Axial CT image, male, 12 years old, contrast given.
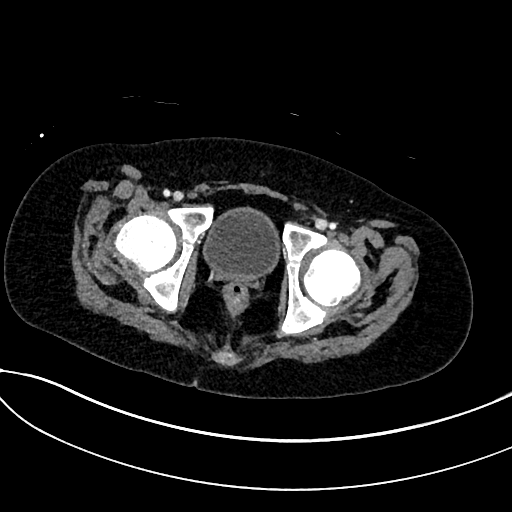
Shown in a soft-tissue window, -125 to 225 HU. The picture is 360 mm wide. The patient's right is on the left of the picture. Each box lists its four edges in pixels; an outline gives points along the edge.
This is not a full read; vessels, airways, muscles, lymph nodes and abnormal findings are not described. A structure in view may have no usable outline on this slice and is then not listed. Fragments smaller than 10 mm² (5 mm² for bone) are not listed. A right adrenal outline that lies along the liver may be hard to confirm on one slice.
On this slice:
Right femoral head: outline (141, 215) (157, 216) (165, 220) (173, 230) (176, 240) (172, 258) (166, 265) (152, 272) (140, 270) (120, 253) (115, 246) (115, 239) (120, 229) (129, 220). Urinary bladder at outline (244, 206) (260, 210) (269, 217) (279, 236) (280, 251) (277, 263) (269, 273) (250, 281) (238, 282) (218, 275) (207, 265) (203, 257) (203, 246) (213, 223) (220, 215). The rectum is at left=222, top=282, right=248, bottom=317. Left femoral head at outline (327, 249) (337, 249) (347, 253) (357, 264) (361, 275) (361, 280) (356, 290) (342, 303) (332, 307) (316, 302) (306, 291) (303, 280) (304, 273) (311, 259). The other bones are at outline (194, 207) (210, 207) (213, 210) (211, 223) (191, 244) (192, 250) (179, 285) (176, 306) (174, 309) (168, 310) (154, 299) (144, 286) (144, 281) (153, 274) (171, 267) (181, 255) (182, 244) (184, 242) (190, 243) (183, 238) (182, 229) (172, 220) (168, 212) (176, 208); outline (286, 224) (307, 229) (320, 234) (326, 239) (324, 244) (316, 248) (310, 248) (302, 256) (298, 270) (298, 284) (302, 295) (324, 311) (325, 315) (320, 323) (295, 333) (287, 333) (282, 329) (289, 298) (287, 267) (290, 260) (282, 239). The skin surface is at outline (203, 137) (253, 140) (306, 152) (365, 178) (433, 218) (459, 249) (471, 283) (471, 324) (457, 354) (435, 373) (396, 387) (322, 399) (246, 401) (120, 367) (30, 325) (16, 313) (2, 281) (2, 252) (22, 198) (49, 165) (74, 150) (94, 144) (147, 144).